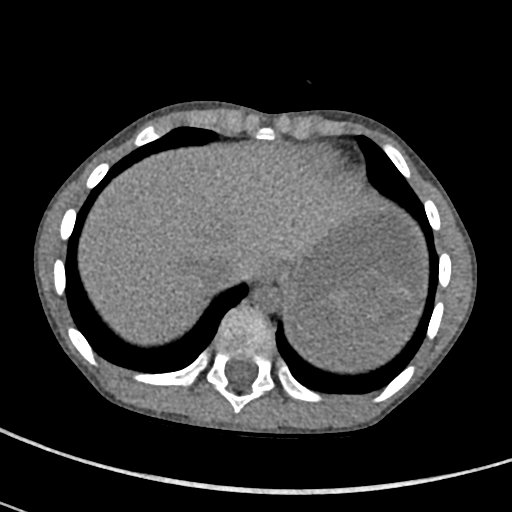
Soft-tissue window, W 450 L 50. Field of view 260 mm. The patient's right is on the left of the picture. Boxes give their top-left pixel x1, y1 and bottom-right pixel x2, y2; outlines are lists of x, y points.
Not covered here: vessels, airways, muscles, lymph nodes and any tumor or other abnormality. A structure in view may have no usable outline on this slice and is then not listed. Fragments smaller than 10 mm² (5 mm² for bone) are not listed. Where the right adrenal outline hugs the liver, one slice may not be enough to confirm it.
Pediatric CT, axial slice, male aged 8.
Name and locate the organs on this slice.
Right lung: outline [182, 126, 210, 130, 217, 137, 203, 145, 183, 145, 152, 153, 113, 177, 89, 209, 77, 241, 77, 271, 87, 298, 106, 326, 133, 346, 153, 348, 178, 340, 194, 326, 215, 297, 240, 284, 246, 285, 247, 294, 223, 315, 211, 341, 189, 364, 174, 371, 149, 373, 108, 361, 93, 349, 77, 327, 66, 298, 66, 254, 80, 209, 108, 171, 132, 151]. The liver is at outline [224, 144, 267, 146, 282, 159, 290, 172, 316, 189, 337, 196, 356, 196, 372, 190, 381, 200, 350, 209, 329, 222, 301, 249, 287, 270, 282, 270, 277, 261, 267, 260, 249, 276, 216, 292, 178, 338, 159, 345, 131, 341, 105, 321, 82, 283, 78, 246, 86, 218, 107, 185, 130, 166, 174, 148]. The spinal canal is at x1=226 y1=359 x2=257 y2=387. Esophagus at x1=254 y1=262 x2=279 y2=284. Left lung at outline [360, 135, 373, 141, 385, 153, 422, 204, 437, 255, 437, 285, 425, 336, 402, 370, 387, 384, 366, 393, 326, 393, 303, 385, 291, 373, 276, 344, 279, 323, 291, 347, 312, 366, 339, 375, 364, 374, 383, 366, 402, 350, 420, 321, 428, 295, 430, 260, 424, 233, 406, 210, 370, 183, 364, 155, 355, 139]. The heart is at outline [313, 139, 343, 140, 353, 144, 360, 151, 365, 172, 365, 187, 362, 191, 350, 195, 333, 193, 310, 183, 289, 168, 283, 158, 284, 150, 294, 142]. The stomach is at outline [378, 205, 400, 208, 421, 231, 428, 257, 427, 288, 421, 304, 394, 321, 354, 333, 321, 337, 289, 334, 285, 322, 288, 283, 298, 256, 326, 227, 342, 216]. The spleen is at outline [418, 310, 420, 313, 417, 321, 400, 348, 383, 363, 365, 371, 344, 373, 322, 369, 306, 360, 290, 342, 292, 338, 323, 340, 354, 336, 389, 326]. Skeleton at x1=54 y1=260 x2=65 y2=294; x1=60 y1=209 x2=75 y2=239; outline [71, 328, 79, 332, 87, 342, 91, 350, 94, 363, 88, 361, 72, 343, 68, 332]; x1=87 y1=164 x2=108 y2=187; x1=135 y1=126 x2=158 y2=145; outline [203, 353, 206, 357, 206, 363, 203, 368, 198, 371, 193, 380, 188, 384, 151, 384, 140, 381, 135, 377, 138, 375, 164, 374, 182, 370, 193, 363]; outline [218, 354, 223, 354, 228, 357, 224, 365, 224, 375, 227, 380, 224, 389, 227, 392, 240, 397, 249, 395, 253, 391, 252, 384, 257, 378, 259, 372, 259, 366, 255, 359, 256, 356, 269, 362, 269, 377, 273, 386, 268, 390, 264, 390, 257, 397, 254, 397, 246, 402, 239, 411, 236, 412, 229, 400, 207, 378, 208, 374, 214, 366, 214, 362]; x1=257 y1=128 x2=273 y2=139; outline [282, 366, 285, 366, 287, 368, 291, 376, 300, 385, 316, 394, 319, 397, 319, 399, 316, 401, 308, 401, 292, 396, 285, 389, 280, 379, 279, 371]; outline [409, 367, 413, 368, 413, 372, 410, 378, 390, 396, 383, 400, 376, 401, 375, 399, 384, 391, 388, 385]; x1=385 y1=145 x2=409 y2=176; x1=425 y1=200 x2=440 y2=229; x1=428 y1=303 x2=443 y2=338; x1=439 y1=254 x2=450 y2=286. Outer skin contour: outline [192, 101, 228, 102, 265, 112, 340, 110, 364, 116, 398, 136, 427, 166, 453, 204, 475, 254, 476, 289, 471, 312, 458, 338, 428, 377, 375, 423, 340, 433, 259, 437, 150, 417, 104, 397, 73, 363, 56, 338, 42, 307, 34, 273, 36, 234, 49, 202, 84, 160, 125, 127, 160, 108].